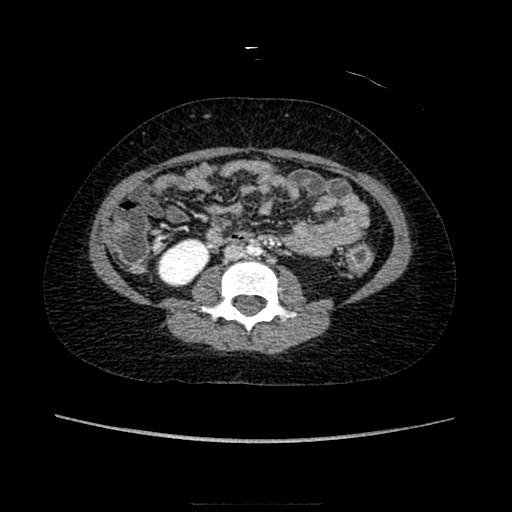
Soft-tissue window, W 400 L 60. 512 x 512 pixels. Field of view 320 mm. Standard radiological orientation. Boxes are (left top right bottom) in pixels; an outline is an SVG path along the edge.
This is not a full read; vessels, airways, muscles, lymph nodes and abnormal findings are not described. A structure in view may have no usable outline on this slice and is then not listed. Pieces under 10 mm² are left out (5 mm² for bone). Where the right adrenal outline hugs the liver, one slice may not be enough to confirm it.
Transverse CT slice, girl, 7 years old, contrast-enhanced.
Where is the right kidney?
At (159 240 208 285); about 6.5 cm² on this slice.
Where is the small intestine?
Outline M234 160H264L282 177L289 176L294 170L306 169L325 180L344 178L368 210L369 223L363 237L338 245L323 257H309L292 251L280 238L290 234L296 223L305 220L311 224H323L340 216L342 208L316 213L311 209L317 195L300 186L301 196L290 199L283 187L275 186L273 192L277 197L270 213L261 215L258 213L260 192L256 190L244 196L238 192L239 186L254 184L258 177L244 169L227 177L217 173L209 175L206 179L215 187L209 193L200 189L187 191L175 185L165 188L158 196L161 207L164 210L169 204L176 206L189 218L184 222L171 223L162 217H153L139 202L127 196L138 185L150 184L160 175L172 173L183 177L201 162L221 165Z; outline M236 202L241 203L242 213L239 216L230 214L226 215L227 219L230 220L232 223L223 227L222 236L226 238L230 230H235L253 233L255 234V237L244 243L231 241L225 243L221 247L208 242L205 238V234L211 224L210 216L205 211V208L211 204L226 207Z; about 39.0 cm² on this slice.
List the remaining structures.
Large intestine: (106 200 148 271); (344 243 373 274); about 12.3 cm² on this slice
Skeleton: outline M245 262H256L272 271L277 280V301L286 312L295 315L284 318L276 314L268 321H257L248 329L243 323L235 319L228 320L218 316L214 317L211 313L202 309V307L213 308L226 298L221 293L223 275L231 266Z with a hole M241 293L261 295L268 303L254 316L246 317L229 301L233 296Z
Outer skin contour: outline M221 96L295 98L334 108L374 133L421 184L445 226L455 262L456 288L451 314L441 336L414 364L387 377L343 385L145 383L109 374L86 363L58 339L44 306V265L58 223L80 185L122 138L146 120L186 102Z